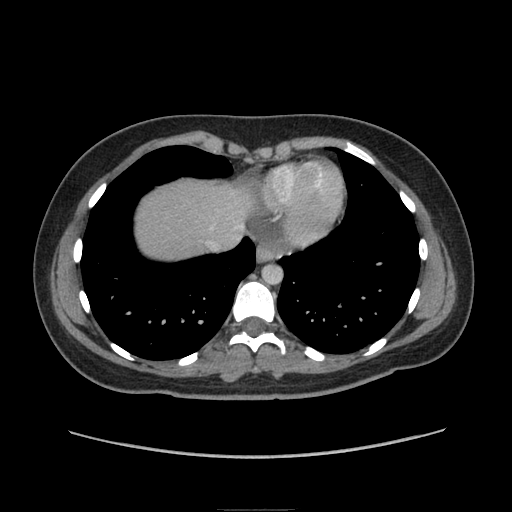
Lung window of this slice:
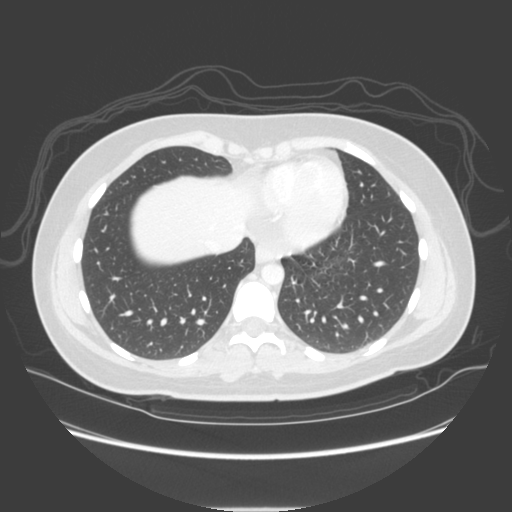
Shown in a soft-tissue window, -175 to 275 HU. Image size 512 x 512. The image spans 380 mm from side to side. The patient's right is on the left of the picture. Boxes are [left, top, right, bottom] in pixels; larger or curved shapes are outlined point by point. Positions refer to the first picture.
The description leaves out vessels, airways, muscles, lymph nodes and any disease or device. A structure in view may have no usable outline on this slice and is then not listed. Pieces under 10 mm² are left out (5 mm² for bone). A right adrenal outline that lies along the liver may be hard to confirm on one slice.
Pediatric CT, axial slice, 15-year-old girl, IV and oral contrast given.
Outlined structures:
- Right breast: outline 137,123 143,126 145,137 136,148 100,176 84,192 77,193 67,186 65,180 67,174 89,149 111,134
- Right lung: outline 167,146 191,146 222,156 231,165 231,172 214,177 181,175 154,185 142,194 131,213 131,238 137,253 148,262 175,264 228,252 248,238 255,248 255,266 237,284 229,312 219,328 197,350 171,359 147,359 115,343 100,326 84,289 80,261 90,212 109,184 144,155
- Liver: outline 183,178 235,182 251,178 255,181 259,206 249,218 242,239 230,249 169,261 146,257 138,246 134,230 138,205 152,190
- Spinal canal: [242, 316, 264, 335]
- Esophagus: [256, 266, 261, 274]
- Heart: outline 307,153 326,154 334,159 345,182 346,200 339,220 325,236 309,245 298,246 286,237 268,211 264,200 264,178 277,165
- Left lung: outline 338,150 366,162 383,177 410,212 419,238 419,270 403,313 379,338 347,353 330,353 309,345 290,330 278,311 278,294 284,279 281,259 303,252 323,240 346,215 348,190
- Left breast: outline 371,127 387,130 417,148 442,176 444,180 442,193 434,197 422,194 366,147 362,136 364,131
- Bones: [73, 240, 81, 261]; [79, 291, 89, 311]; [88, 184, 105, 206]; [111, 344, 132, 359]; [179, 353, 196, 365]; outline 243,332 252,338 256,338 263,333 272,333 283,342 285,350 282,353 281,348 277,344 270,341 263,342 255,351 253,351 246,343 230,343 232,337; [233, 282, 274, 321]; [305, 347, 323, 361]; outline 348,143 366,153 373,160 373,163 347,151 346,148 348,146; [365, 339, 385, 355]; [400, 192, 415, 211]; [408, 289, 419, 311]; [419, 240, 428, 259]
- Skin surface: outline 182,114 343,116 384,128 419,149 448,185 471,246 471,308 453,345 423,365 400,369 342,391 295,399 193,399 162,393 126,393 103,387 79,373 53,343 36,302 34,253 44,215 67,172 93,145 133,124